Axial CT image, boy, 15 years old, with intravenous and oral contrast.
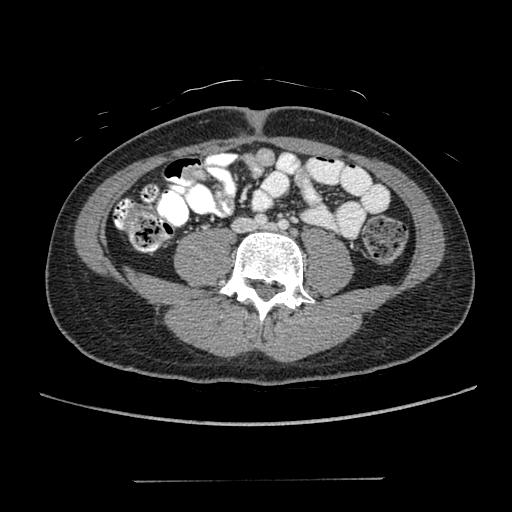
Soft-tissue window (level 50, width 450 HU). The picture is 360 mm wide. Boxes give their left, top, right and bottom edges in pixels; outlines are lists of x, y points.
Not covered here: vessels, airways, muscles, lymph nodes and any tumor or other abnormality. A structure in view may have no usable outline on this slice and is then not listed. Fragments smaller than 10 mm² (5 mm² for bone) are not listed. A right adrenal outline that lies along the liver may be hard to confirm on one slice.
Outlined structures:
Small intestine: outline (261, 148) (269, 148) (277, 156) (288, 151) (302, 161) (320, 156) (357, 164) (367, 171) (374, 184) (381, 183) (389, 188) (390, 203) (381, 213) (369, 213) (356, 238) (347, 239) (318, 225) (302, 222) (301, 213) (306, 202) (291, 175) (287, 193) (267, 211) (254, 212) (251, 208) (252, 193) (273, 168) (268, 167) (254, 179) (247, 163) (236, 161) (227, 168) (237, 183) (234, 210) (230, 216) (219, 218) (190, 210) (186, 221) (176, 225) (158, 213) (158, 199) (169, 185) (162, 179) (162, 169) (171, 160) (187, 155) (255, 153)
Large intestine: outline (148, 185) (157, 187) (155, 211) (160, 218) (171, 224) (175, 233) (162, 246) (145, 253) (135, 249) (130, 244) (128, 236) (115, 227) (111, 214) (118, 200) (127, 195) (138, 195); left=362, top=216, right=408, bottom=261
Bones: outline (260, 232) (286, 236) (295, 243) (302, 258) (301, 284) (311, 300) (293, 307) (284, 303) (274, 304) (262, 319) (252, 300) (246, 298) (240, 301) (235, 292) (226, 294) (221, 291) (233, 275) (236, 254) (242, 241) (251, 234) with a hole (243, 275) (263, 279) (267, 283) (277, 281) (284, 286) (284, 290) (265, 302) (254, 289) (242, 282)
Skin surface: outline (217, 106) (252, 109) (303, 106) (323, 110) (376, 130) (421, 162) (453, 202) (471, 249) (475, 277) (473, 297) (456, 331) (426, 353) (400, 365) (351, 377) (285, 385) (189, 383) (159, 379) (115, 369) (81, 353) (56, 325) (46, 297) (48, 249) (64, 202) (79, 180) (99, 160) (127, 140) (168, 120)